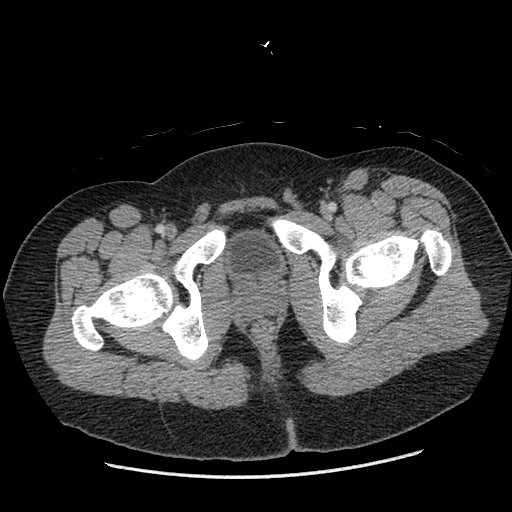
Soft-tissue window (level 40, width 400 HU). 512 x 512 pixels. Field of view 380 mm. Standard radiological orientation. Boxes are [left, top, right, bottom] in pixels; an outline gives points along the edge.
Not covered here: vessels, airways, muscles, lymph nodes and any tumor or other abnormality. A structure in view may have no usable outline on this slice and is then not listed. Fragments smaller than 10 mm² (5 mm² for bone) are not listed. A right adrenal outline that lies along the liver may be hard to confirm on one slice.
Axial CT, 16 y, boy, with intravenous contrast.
Anatomy:
Bladder: outline 247,231 257,231 269,236 276,243 282,256 283,264 279,275 273,281 261,287 241,285 235,282 228,272 226,258 230,242 236,235
Upper right femur: outline 146,274 158,275 167,283 171,292 167,311 151,323 135,327 121,326 91,315 89,321 101,338 102,344 95,349 87,349 80,345 75,338 72,317 82,304 93,302 111,288
Upper left femur: outline 427,231 438,232 450,247 451,257 445,272 435,274 428,255 421,249 413,256 411,267 391,283 367,287 354,283 350,278 348,262 361,249 388,238 416,239
Remaining bones: outline 213,230 218,230 223,234 224,243 221,251 208,263 198,262 191,273 191,279 199,291 207,347 200,356 190,359 180,352 173,338 162,326 177,306 184,309 190,304 190,293 178,279 175,271 176,266 192,245; outline 278,220 292,222 318,235 335,258 328,272 330,285 336,290 346,286 359,298 360,303 355,312 355,332 347,341 337,341 324,330 324,310 318,283 322,265 321,256 312,248 302,253 288,249 276,232 274,224
Body surface (skin): outline 250,142 283,144 326,158 388,146 412,148 454,171 478,192 510,244 511,272 510,293 499,332 475,386 459,405 391,439 357,449 291,453 268,461 237,463 159,457 119,447 67,425 53,411 32,379 18,349 4,303 4,284 24,239 48,211 79,190 124,180 149,182 197,154